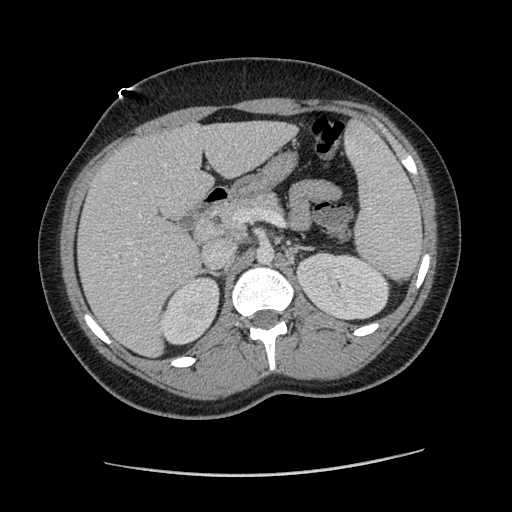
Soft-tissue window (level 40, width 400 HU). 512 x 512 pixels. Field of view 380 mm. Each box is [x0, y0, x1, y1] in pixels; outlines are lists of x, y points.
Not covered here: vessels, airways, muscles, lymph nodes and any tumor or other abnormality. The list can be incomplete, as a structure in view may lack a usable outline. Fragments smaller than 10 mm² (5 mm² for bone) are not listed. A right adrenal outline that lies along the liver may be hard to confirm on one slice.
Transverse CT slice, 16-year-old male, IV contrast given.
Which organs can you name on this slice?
Liver, right kidney, gallbladder, pancreas, duodenum, stomach, vertebral canal, small bowel, left kidney, large bowel and spleen.
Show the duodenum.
Outline 217,186 223,186 227,189 229,192 228,198 210,213 205,215 200,214 200,206 212,190.
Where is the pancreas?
Outline 269,192 273,193 275,196 280,209 279,212 256,207 243,208 232,217 227,226 218,235 209,239 204,239 198,234 199,226 230,200 255,198.
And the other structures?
Liver: outline 256,121 284,122 296,126 297,130 260,163 233,177 223,176 205,152 201,152 199,169 212,176 213,184 195,209 178,219 171,218 196,244 200,256 199,271 177,285 161,304 158,324 162,352 150,356 128,347 100,321 90,305 80,276 79,229 86,196 95,176 119,148 147,134 182,125
Right kidney: outline 197,277 211,278 216,284 217,302 213,318 203,333 195,339 185,343 170,341 162,332 161,314 173,294 182,285
Gallbladder: [181, 218, 193, 228]
Stomach: outline 285,151 293,152 296,155 296,159 288,173 273,187 264,193 250,197 240,197 235,193 233,185 236,180 253,174 273,158
Vertebral canal: [253, 310, 277, 328]
Small bowel: outline 312,178 324,179 335,183 341,188 341,195 337,199 331,197 314,199 309,204 311,225 307,229 295,231 290,227 289,222 289,190 294,184
Left kidney: outline 318,253 353,256 378,271 388,286 388,295 382,307 369,317 345,319 330,315 317,306 299,281 298,267 305,259
Large bowel: [311, 116, 344, 161]; [313, 200, 353, 242]
Spleen: outline 351,118 363,121 381,139 408,178 417,200 421,224 420,254 413,272 403,281 377,269 356,248 354,230 360,212 359,180 344,149 345,128
Bone: outline 87,315 100,327 108,338 109,342 104,341 93,332 86,322 85,317; [172, 356, 194, 367]; [232, 268, 293, 316]; outline 281,322 285,324 287,330 283,334 278,334 275,338 274,367 273,369 271,369 264,343 260,339 252,339 250,337 250,329 260,328 268,330; outline 374,323 376,323 378,326 371,333 362,336 356,335 354,333 355,330 358,328; [402, 156, 415, 172]; outline 426,255 429,257 428,268 423,280 417,286 416,282 418,278 419,268 423,257
Body surface (skin): outline 247,57 302,60 342,72 383,96 425,133 441,156 457,197 461,226 457,271 439,322 426,345 403,370 377,385 334,397 282,393 239,413 215,419 178,419 156,415 137,409 108,392 84,368 61,336 50,314 40,278 38,236 42,217 63,171 104,112 122,93 145,78 176,66